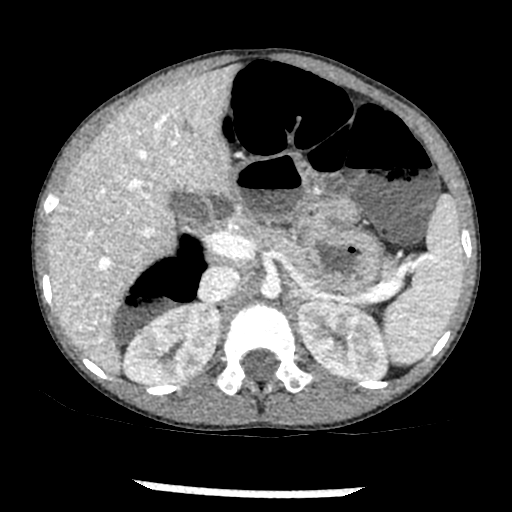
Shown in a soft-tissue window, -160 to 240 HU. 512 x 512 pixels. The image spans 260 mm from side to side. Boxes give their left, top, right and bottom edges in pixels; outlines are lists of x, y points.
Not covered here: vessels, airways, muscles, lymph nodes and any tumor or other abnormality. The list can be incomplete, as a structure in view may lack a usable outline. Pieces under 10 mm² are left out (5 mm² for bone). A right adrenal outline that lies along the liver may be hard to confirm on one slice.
Axial CT image, boy aged 8, with intravenous contrast.
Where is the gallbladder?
Outline (175, 187) (191, 189) (198, 193) (205, 200) (210, 213) (210, 220) (207, 226) (198, 227) (192, 225) (178, 219) (170, 213) (165, 205) (165, 198) (168, 191).
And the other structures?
Liver: outline (236, 63) (240, 65) (231, 77) (219, 127) (229, 157) (229, 188) (214, 184) (200, 188) (174, 184) (165, 191) (163, 206) (174, 223) (173, 246) (137, 273) (115, 307) (111, 334) (120, 370) (112, 373) (94, 362) (74, 343) (58, 313) (49, 265) (49, 234) (56, 207) (85, 152) (124, 109) (162, 88)
Large bowel: outline (183, 231) (200, 238) (208, 261) (195, 298) (152, 316) (126, 344) (119, 346) (113, 336) (112, 324) (122, 298) (148, 265) (173, 250) (179, 233); outline (256, 58) (280, 60) (332, 80) (354, 100) (383, 104) (410, 126) (430, 155) (439, 177) (439, 190) (424, 235) (418, 242) (395, 244) (384, 239) (346, 182) (339, 175) (313, 170) (300, 151) (291, 149) (255, 156) (224, 139) (222, 122) (234, 76) (247, 62)
Right kidney: outline (198, 303) (209, 304) (219, 313) (217, 339) (208, 360) (189, 376) (172, 383) (143, 384) (130, 379) (124, 372) (123, 361) (134, 336) (161, 314)
Duodenum: outline (209, 186) (214, 186) (224, 190) (236, 201) (239, 206) (239, 211) (234, 217) (222, 222) (217, 222) (212, 218) (209, 204) (201, 192) (203, 188)
Stomach: outline (285, 153) (294, 156) (314, 196) (351, 200) (359, 211) (355, 226) (378, 241) (381, 249) (379, 268) (364, 285) (343, 292) (331, 288) (317, 270) (300, 226) (251, 217) (240, 204) (230, 182) (233, 167) (247, 160)
Pancreas: outline (249, 225) (259, 225) (272, 228) (298, 244) (305, 251) (316, 273) (328, 289) (319, 289) (309, 284) (292, 261) (280, 251) (262, 245) (238, 233) (238, 230) (241, 227); left=381, top=254, right=398, bottom=279
Vertebral canal: outline (254, 349) (269, 350) (277, 357) (278, 363) (275, 370) (272, 373) (264, 376) (256, 376) (248, 373) (243, 368) (241, 363) (243, 355) (248, 351)
Left adrenal: left=292, top=290, right=314, bottom=304
Left kidney: outline (312, 301) (350, 306) (365, 312) (375, 321) (388, 359) (387, 370) (382, 377) (367, 381) (349, 379) (328, 370) (313, 357) (302, 341) (298, 325) (299, 308)
Small bowel: outline (308, 170) (323, 176) (334, 176) (341, 179) (347, 187) (349, 195) (331, 196) (323, 194) (313, 183) (308, 174)
Spleen: outline (445, 193) (453, 198) (460, 234) (461, 277) (457, 300) (446, 326) (432, 346) (415, 361) (396, 365) (390, 360) (386, 346) (384, 312) (412, 285) (418, 263) (433, 257) (427, 246) (426, 234) (438, 198)
Bone: left=42, top=277, right=51, bottom=301; left=44, top=196, right=57, bottom=211; left=84, top=360, right=104, bottom=377; left=149, top=385, right=175, bottom=394; outline (257, 305) (277, 310) (287, 321) (293, 338) (294, 363) (310, 376) (308, 382) (297, 391) (288, 389) (277, 376) (280, 360) (273, 351) (265, 347) (250, 349) (241, 356) (239, 363) (243, 378) (233, 393) (225, 392) (218, 384) (227, 365) (224, 347) (232, 321) (242, 310); left=362, top=381, right=385, bottom=388; left=433, top=333, right=448, bottom=353; left=462, top=231, right=471, bottom=254
Body surface (skin): outline (220, 50) (306, 52) (329, 58) (372, 78) (408, 100) (438, 127) (467, 177) (476, 209) (480, 246) (479, 281) (467, 323) (450, 354) (426, 382) (397, 403) (357, 423) (321, 432) (242, 429) (212, 433) (161, 423) (120, 405) (92, 386) (61, 352) (44, 321) (32, 271) (32, 223) (42, 185) (61, 147) (92, 111) (125, 88) (177, 62)